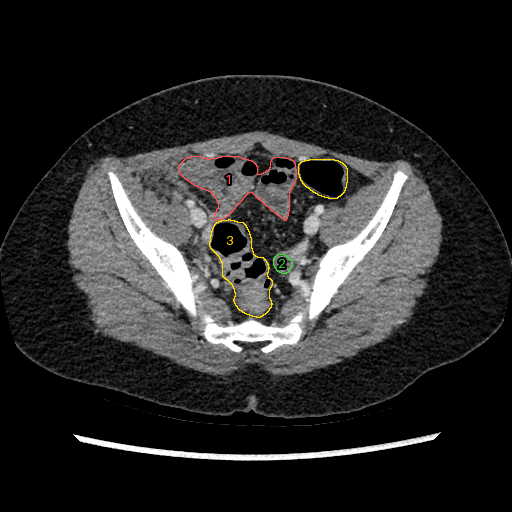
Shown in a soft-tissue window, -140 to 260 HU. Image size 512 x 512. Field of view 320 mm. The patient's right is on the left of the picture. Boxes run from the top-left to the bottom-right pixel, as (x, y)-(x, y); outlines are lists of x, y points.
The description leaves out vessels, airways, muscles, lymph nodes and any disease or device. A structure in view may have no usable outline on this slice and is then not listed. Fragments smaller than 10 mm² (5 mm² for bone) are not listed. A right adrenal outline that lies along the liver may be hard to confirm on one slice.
Axial CT image, 10-year-old female, contrast-enhanced.
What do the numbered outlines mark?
1: small intestine
2: gonad (ovary)
3: large intestine
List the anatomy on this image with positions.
Small intestine: outline (228, 155) (253, 161) (258, 174) (269, 168) (273, 157) (294, 161) (296, 179) (289, 193) (286, 220) (251, 192) (226, 217) (214, 219) (218, 207) (215, 197) (185, 179) (178, 171) (178, 166) (191, 156) (209, 159)
Large intestine: outline (228, 219) (243, 222) (246, 225) (251, 237) (253, 253) (258, 257) (263, 257) (269, 267) (267, 275) (272, 280) (269, 290) (272, 304) (269, 310) (260, 317) (246, 314) (237, 308) (233, 301) (234, 289) (222, 276) (222, 263) (209, 246) (214, 224); (298, 159)-(347, 198)
Gonad (ovary): (273, 254)-(292, 273)
Bones: outline (109, 172) (118, 179) (134, 211) (145, 226) (156, 237) (172, 245) (181, 254) (190, 276) (196, 277) (191, 282) (195, 314) (178, 300) (165, 280) (132, 239) (113, 196); outline (300, 314) (301, 320) (297, 323) (301, 329) (301, 333) (297, 341) (292, 344) (282, 344) (268, 352) (264, 352) (262, 349) (272, 342) (270, 339) (256, 341) (234, 339) (232, 343) (241, 349) (239, 351) (234, 351) (222, 343) (213, 343) (209, 341) (204, 334) (207, 325) (204, 319) (206, 316) (220, 327) (237, 326) (252, 320) (266, 327) (283, 328) (289, 325) (291, 321); outline (399, 171) (407, 177) (401, 186) (392, 213) (381, 235) (337, 287) (328, 303) (310, 318) (310, 297) (320, 262) (331, 248) (347, 243) (366, 227) (389, 191) (394, 175)
Skin surface: outline (231, 74) (295, 76) (350, 90) (398, 114) (447, 153) (481, 193) (510, 244) (510, 297) (501, 322) (490, 337) (463, 357) (422, 375) (383, 403) (353, 413) (311, 419) (252, 413) (192, 413) (70, 381) (44, 369) (24, 354) (16, 342) (1, 297) (0, 244) (1, 237) (31, 192) (76, 140) (114, 112) (179, 84)